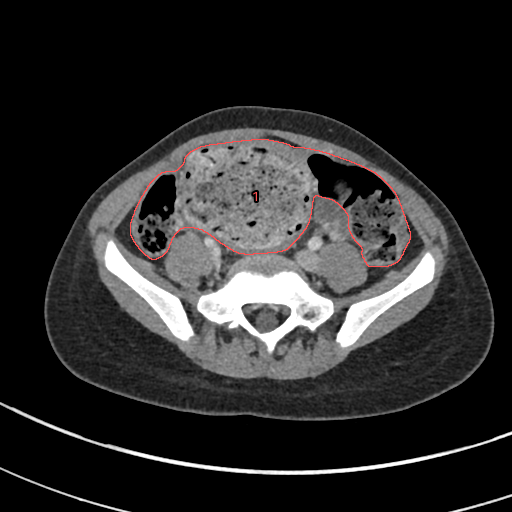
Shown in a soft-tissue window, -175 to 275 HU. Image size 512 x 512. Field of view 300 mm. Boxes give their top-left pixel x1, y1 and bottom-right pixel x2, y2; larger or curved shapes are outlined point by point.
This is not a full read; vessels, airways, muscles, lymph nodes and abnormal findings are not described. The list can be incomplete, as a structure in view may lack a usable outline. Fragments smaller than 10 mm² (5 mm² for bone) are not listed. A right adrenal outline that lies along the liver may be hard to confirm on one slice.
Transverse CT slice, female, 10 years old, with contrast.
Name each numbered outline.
1: large intestine
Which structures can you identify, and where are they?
Large intestine: outline [251, 139, 268, 139, 319, 150, 379, 175, 395, 192, 410, 231, 409, 242, 400, 259, 388, 266, 368, 266, 362, 257, 361, 247, 349, 231, 345, 211, 333, 200, 317, 195, 313, 198, 306, 228, 285, 250, 238, 253, 201, 229, 184, 227, 174, 235, 162, 256, 151, 259, 145, 255, 130, 235, 130, 222, 149, 183, 161, 172, 176, 170, 185, 156, 200, 146]
Skeleton: outline [109, 241, 113, 242, 123, 258, 142, 277, 179, 300, 185, 312, 187, 322, 193, 332, 186, 340, 174, 335, 148, 302, 106, 267, 104, 256]; outline [242, 271, 265, 277, 283, 271, 294, 272, 313, 292, 331, 301, 333, 312, 312, 330, 306, 325, 296, 325, 269, 351, 264, 341, 240, 324, 229, 327, 230, 321, 212, 321, 198, 309, 201, 296, 221, 289] with a hole [250, 302, 285, 304, 291, 309, 291, 313, 279, 327, 260, 334, 246, 320, 241, 310, 244, 303]; outline [427, 253, 431, 255, 434, 261, 434, 272, 431, 280, 391, 305, 378, 315, 353, 343, 343, 347, 336, 338, 350, 307, 355, 303, 379, 296, 394, 288, 415, 269]
Outer skin contour: outline [233, 106, 303, 110, 342, 122, 393, 156, 445, 205, 483, 274, 494, 315, 493, 336, 487, 354, 465, 380, 432, 399, 395, 413, 360, 419, 292, 421, 201, 415, 149, 405, 95, 387, 74, 375, 61, 362, 46, 331, 45, 293, 62, 244, 86, 201, 112, 175, 176, 128, 202, 114]